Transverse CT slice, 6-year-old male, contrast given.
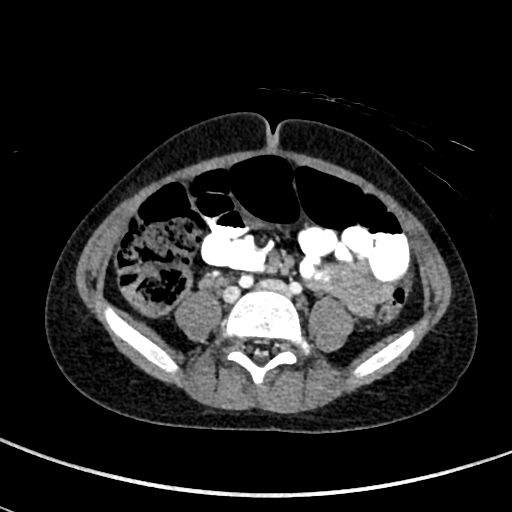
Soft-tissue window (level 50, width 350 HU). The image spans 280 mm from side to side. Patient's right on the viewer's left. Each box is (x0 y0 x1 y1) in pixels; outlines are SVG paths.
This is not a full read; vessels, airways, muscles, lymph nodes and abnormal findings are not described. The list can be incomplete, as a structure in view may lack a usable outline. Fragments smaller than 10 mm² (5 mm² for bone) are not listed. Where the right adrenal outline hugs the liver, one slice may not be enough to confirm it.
Structures:
Large intestine: outline M172 180L185 184L208 231L190 266V288L171 311L161 317L150 318L138 311L121 293L116 280L114 254L136 208L154 190Z; outline M262 154H274L288 160L295 183L297 169L305 165L358 185L364 199L357 221L343 228L320 225L308 216L301 201L298 219L288 225L268 223L249 213L229 187L228 169L237 160Z; outline M409 268H413L414 274L407 299L402 309L395 320L389 325L378 324L377 316L381 307Z
Small intestine: outline M219 166L227 168L226 182L235 201L250 216L271 226L255 229L251 233L253 240L262 247L271 238L274 240L273 247L258 273L214 265L202 258L201 247L210 231V225L198 209L187 183L196 172Z; outline M367 190L382 198L397 215L409 250L406 269L386 298L376 306L375 315L371 318L356 315L326 291L309 290L304 286L299 275L304 252L297 239L298 231L307 223L332 230L355 226Z
Bones: outline M109 308L129 326L162 350L174 363L176 366L175 369L170 371L166 370L148 359L141 352L118 335L111 328L106 318V311Z; outline M265 291L279 294L291 303L297 315L301 341L283 337L240 336L227 332L228 319L240 299L250 293Z; outline M234 351L242 353L256 366L260 368H263L278 354L286 351L293 354L296 360L293 363H280L266 370L261 381L259 383H256L254 381L252 374L245 367L238 362L228 358L230 353Z; (303 347 309 355); outline M409 331L413 333V337L409 343L395 357L368 373L363 375H360L358 372L356 373V369L364 362Z
Skin surface: outline M231 112H251L273 122L314 120L346 130L371 144L390 160L435 213L465 266L477 315V337L471 361L452 391L435 406L397 423L338 434L170 427L110 411L83 395L64 376L48 344L45 308L54 267L70 235L96 202L152 149L188 126Z